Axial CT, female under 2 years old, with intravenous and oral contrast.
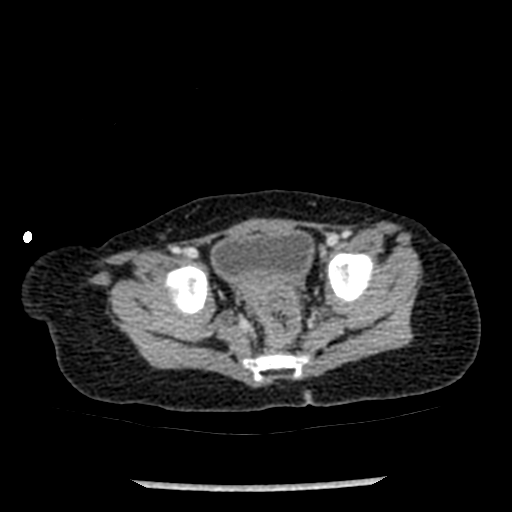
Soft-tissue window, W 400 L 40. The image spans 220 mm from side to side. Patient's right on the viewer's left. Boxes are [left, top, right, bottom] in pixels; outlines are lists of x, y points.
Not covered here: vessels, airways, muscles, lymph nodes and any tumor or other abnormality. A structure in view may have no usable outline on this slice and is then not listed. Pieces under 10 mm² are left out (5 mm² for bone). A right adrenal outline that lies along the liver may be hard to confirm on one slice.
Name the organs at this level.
Urinary bladder, rectum and uterus and cervix.
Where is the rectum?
At [253, 284, 301, 346]; 4.1 cm².
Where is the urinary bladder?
Outline 291,230 301,230 310,235 313,240 311,263 302,277 294,278 266,269 253,269 233,278 225,278 216,272 212,264 210,256 212,247 223,238 274,234; 7.3 cm².
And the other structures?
- Uterus and cervix: outline 252,271 266,271 279,274 286,277 288,279 288,282 278,282 268,285 247,299 240,293 233,284 227,280 234,280; 1.7 cm²
- Bones: [166, 266, 206, 313]; outline 273,355 293,356 296,358 305,357 307,361 301,364 300,374 297,376 295,375 295,367 270,367 258,371 261,377 259,380 255,379 255,374 253,370 250,367 247,367 243,361 245,359 255,360 263,356; [328, 254, 372, 300]
- Skin surface: outline 270,189 314,192 384,208 415,220 445,243 463,265 479,311 479,344 466,371 445,387 410,397 246,412 181,412 107,403 83,394 69,382 58,364 47,333 29,312 23,298 24,281 39,257 57,248 103,241 192,200